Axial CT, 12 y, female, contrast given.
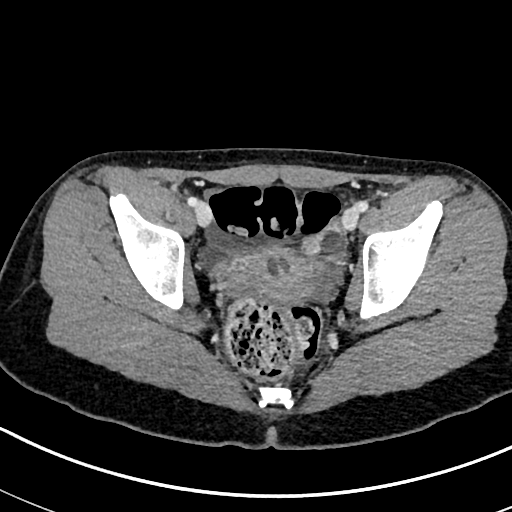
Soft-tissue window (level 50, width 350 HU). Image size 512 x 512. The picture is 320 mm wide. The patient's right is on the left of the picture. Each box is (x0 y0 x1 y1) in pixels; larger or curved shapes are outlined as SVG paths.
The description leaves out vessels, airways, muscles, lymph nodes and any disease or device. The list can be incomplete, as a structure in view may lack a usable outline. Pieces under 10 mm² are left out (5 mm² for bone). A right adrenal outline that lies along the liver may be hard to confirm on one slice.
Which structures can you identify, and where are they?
| Label | Position |
|---|---|
| Large intestine | outline M248 184L333 192L341 198V215L330 230L293 240L230 237L215 225L207 198L221 188Z |
| Rectum | outline M240 297L318 308L323 327L315 360L294 375L270 382L255 381L238 371L224 354L222 327L228 304Z |
| Uterus and cervix | outline M268 246L289 248L308 262L317 281V289L312 295L293 300L278 299L246 293L233 284L230 271L234 261L240 256Z |
| Gonad (ovary) | (200 241 228 269) |
| Bones | outline M120 193L146 221L171 229L182 239L183 299L176 309L154 298L129 264L110 206V197Z; (259 387 293 408); outline M435 200L441 204L442 214L415 283L393 309L363 318L360 310L364 291L363 246L366 239L373 233L404 228Z |
| Skin surface | outline M207 148H307L435 160L459 166L481 179L511 208L510 395L415 435L362 447L333 451L201 448L163 441L118 425L87 419L55 401L30 393L2 372L1 260L41 195L72 166L97 154L119 150Z |